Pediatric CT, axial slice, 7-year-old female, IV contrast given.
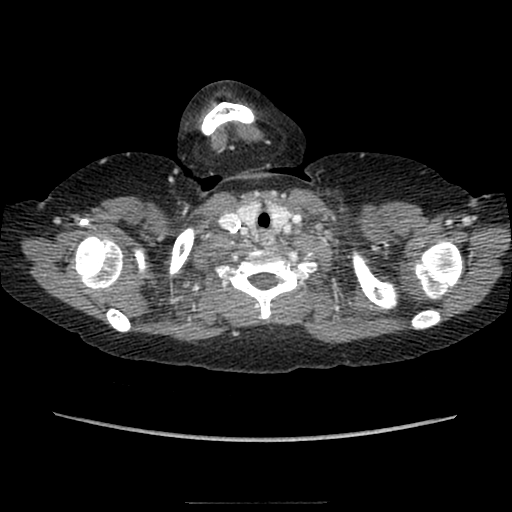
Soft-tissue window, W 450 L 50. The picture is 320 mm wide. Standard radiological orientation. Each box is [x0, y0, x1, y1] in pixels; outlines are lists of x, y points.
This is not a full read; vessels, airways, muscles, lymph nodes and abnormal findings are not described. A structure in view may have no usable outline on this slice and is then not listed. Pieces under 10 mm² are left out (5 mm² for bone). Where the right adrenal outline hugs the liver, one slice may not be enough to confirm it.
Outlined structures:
Spinal canal: [251, 274, 276, 288]
Esophagus: [258, 233, 276, 246]
Bones: [76, 236, 122, 288]; [106, 309, 130, 331]; [135, 250, 144, 269]; outline 187,229 191,230 193,235 191,249 181,266 175,272 172,272 170,270 170,266 173,246 177,238; outline 222,102 229,102 245,106 251,111 253,119 247,123 238,120 229,120 217,126 211,133 205,133 201,128 204,118 211,110; outline 273,257 284,261 286,266 288,262 290,264 313,262 316,265 315,269 309,271 307,276 293,289 282,292 272,298 269,302 270,314 268,317 262,318 259,317 261,314 259,302 253,296 234,287 223,275 220,276 216,269 226,266 230,268 232,266 238,266 242,262 250,262 255,265 259,263 261,265 with a hole 260,271 275,273 286,281 268,290 259,290 251,285 246,278; outline 356,258 360,258 363,260 364,264 375,278 381,282 385,282 392,285 395,297 394,305 388,308 382,308 368,298 362,289 356,273; [412, 310, 439, 327]; [415, 242, 462, 297]
Skin surface: outline 226,80 240,82 259,91 287,115 302,132 310,158 344,152 392,154 424,164 473,194 499,196 510,214 511,272 510,297 498,317 460,341 402,361 305,368 281,373 243,373 127,359 106,353 28,308 1,286 1,216 6,209 18,202 44,197 70,175 100,158 125,152 171,154 176,147 182,115 190,100 205,86